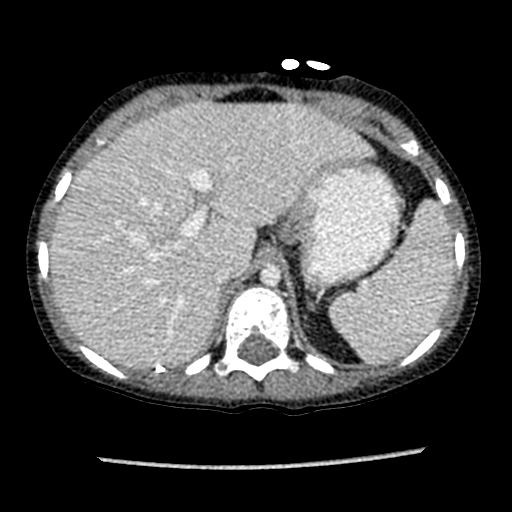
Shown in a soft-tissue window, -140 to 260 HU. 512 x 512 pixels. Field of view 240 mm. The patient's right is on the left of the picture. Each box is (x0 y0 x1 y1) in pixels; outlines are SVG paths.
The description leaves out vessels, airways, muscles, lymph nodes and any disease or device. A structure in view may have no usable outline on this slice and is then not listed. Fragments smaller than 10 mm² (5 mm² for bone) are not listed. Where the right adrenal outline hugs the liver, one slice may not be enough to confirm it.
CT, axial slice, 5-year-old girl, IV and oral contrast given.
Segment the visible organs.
| Organ or tissue | Where |
|---|---|
| Liver | outline M192 102L308 106L351 130L370 145L371 153L331 159L320 164L304 179L289 207L260 226L253 238L245 268L219 295L211 338L199 354L165 367L121 365L92 349L73 328L59 303L50 268L57 223L72 183L97 150L156 114Z |
| Spinal canal | (242 336 271 363) |
| Esophagus | (279 218 304 243) |
| Stomach | outline M357 163L371 164L383 170L393 182L402 211L399 229L385 256L371 269L341 284L317 287L304 271L293 223L303 202L323 176L341 166Z |
| Left adrenal gland | (307 299 315 312) |
| Spleen | outline M427 196L444 210L453 237L455 262L447 299L423 341L394 361L373 364L363 358L337 330L329 308L339 296L357 288L396 252L404 241L412 216Z |
| Skeleton | (38 242 48 276); (55 172 71 200); outline M83 347L91 350L106 360L114 368L121 372L123 377H119L98 367L86 357L81 349Z; (186 356 208 374); outline M252 288L267 289L286 305L287 343L281 348L261 333L256 325H253L249 329L250 333L239 344L236 355L249 364L260 366L283 353L297 363V369L292 371L288 367L275 368L259 380L238 369L220 376L214 368L226 353V328L229 324L230 310L235 299Z; (307 355 332 372); (402 140 417 155); outline M435 329L439 330V334L431 346L414 360L402 364L405 358L410 355Z; (435 180 450 203); (455 233 464 266) |
| Outer skin contour | outline M283 68L349 76L391 93L411 110L454 171L473 213L481 259L477 305L457 352L443 367L414 385L372 401L333 409L244 407L206 410L170 407L117 393L69 369L42 333L32 306L26 271V241L32 210L63 149L102 102L139 80L179 71H271Z |